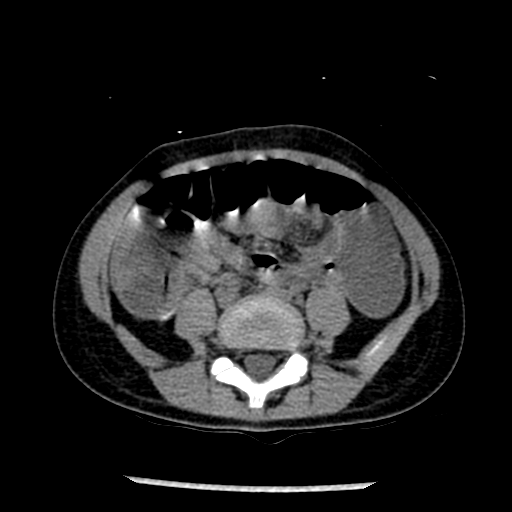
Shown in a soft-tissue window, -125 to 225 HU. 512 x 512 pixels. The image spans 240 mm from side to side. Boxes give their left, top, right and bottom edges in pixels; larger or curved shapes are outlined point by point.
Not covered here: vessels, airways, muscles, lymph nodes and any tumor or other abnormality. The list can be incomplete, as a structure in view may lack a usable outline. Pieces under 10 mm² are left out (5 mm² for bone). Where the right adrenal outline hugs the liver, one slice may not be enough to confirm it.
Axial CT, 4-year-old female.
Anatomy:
| Label | Position |
|---|---|
| Large bowel | outline (200, 167) (210, 169) (209, 186) (214, 200) (213, 217) (207, 223) (217, 226) (232, 242) (243, 248) (281, 257) (287, 264) (287, 272) (279, 281) (267, 284) (223, 261) (221, 270) (213, 273) (181, 259) (188, 271) (188, 284) (176, 310) (164, 320) (139, 319) (122, 304) (110, 284) (109, 260) (118, 227) (134, 206) (140, 206) (153, 216) (157, 227) (169, 210) (187, 200) (192, 188) (190, 172) |
| Small bowel | outline (177, 172) (187, 173) (190, 181) (190, 188) (187, 196) (181, 203) (168, 208) (159, 217) (157, 217) (136, 200) (135, 198) (142, 193) (154, 179); outline (260, 157) (286, 158) (337, 172) (361, 183) (381, 200) (395, 225) (405, 268) (403, 298) (390, 315) (375, 318) (362, 313) (339, 288) (327, 282) (294, 296) (276, 290) (273, 287) (288, 275) (298, 251) (280, 240) (240, 235) (215, 222) (217, 203) (211, 184) (212, 167) |
| Bone | outline (294, 354) (298, 354) (305, 359) (305, 372) (296, 382) (270, 390) (265, 395) (260, 407) (252, 407) (250, 405) (250, 397) (245, 391) (233, 384) (220, 381) (212, 373) (214, 362) (217, 359) (224, 357) (253, 383) (263, 384) (277, 374) |
| Body surface (skin) | outline (272, 124) (315, 126) (346, 138) (382, 166) (439, 231) (455, 263) (465, 308) (463, 343) (449, 376) (430, 397) (408, 411) (377, 421) (309, 433) (290, 430) (269, 433) (199, 431) (133, 413) (103, 399) (70, 370) (56, 343) (52, 323) (56, 276) (78, 224) (120, 178) (155, 148) (181, 138) |